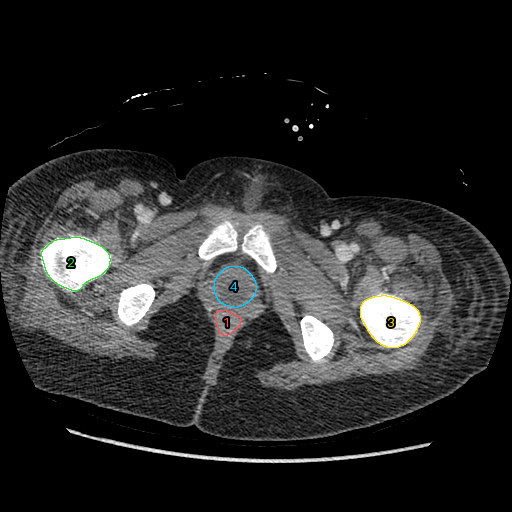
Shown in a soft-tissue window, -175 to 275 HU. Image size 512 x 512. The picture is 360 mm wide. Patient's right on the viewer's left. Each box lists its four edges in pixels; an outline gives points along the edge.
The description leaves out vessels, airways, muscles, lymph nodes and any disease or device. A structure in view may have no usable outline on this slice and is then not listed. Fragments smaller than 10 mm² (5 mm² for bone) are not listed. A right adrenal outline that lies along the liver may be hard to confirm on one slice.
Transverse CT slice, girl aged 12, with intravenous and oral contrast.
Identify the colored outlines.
1: rectum
2: right proximal femur
3: left proximal femur
4: urinary bladder
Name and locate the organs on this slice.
| Structure | Location |
|---|---|
| Urinary bladder | outline (228, 266) (240, 266) (245, 268) (252, 275) (256, 283) (254, 296) (247, 303) (238, 307) (223, 304) (217, 299) (214, 293) (213, 286) (216, 276) |
| Rectum | outline (219, 310) (229, 311) (239, 316) (241, 319) (241, 322) (238, 327) (227, 335) (221, 334) (216, 324) (215, 313) |
| Right proximal femur | outline (70, 237) (84, 238) (102, 246) (108, 252) (110, 258) (108, 268) (101, 275) (87, 281) (76, 291) (54, 282) (47, 274) (41, 256) (42, 249) (53, 240) |
| Left proximal femur | outline (381, 295) (391, 296) (411, 304) (418, 310) (420, 315) (420, 322) (413, 336) (405, 344) (398, 347) (387, 347) (377, 342) (371, 336) (360, 317) (362, 302) (368, 298) |
| Other bones | outline (141, 283) (148, 284) (152, 287) (154, 291) (154, 298) (144, 315) (135, 323) (127, 325) (120, 319) (118, 315) (118, 303) (120, 301) (120, 295) (124, 290); outline (226, 222) (231, 224) (236, 233) (236, 248) (230, 251) (224, 251) (219, 253) (209, 259) (200, 257) (198, 253) (200, 246) (218, 226); outline (255, 226) (260, 226) (268, 239) (269, 245) (276, 262) (276, 267) (272, 272) (269, 272) (263, 268) (252, 256) (242, 249) (245, 235); outline (306, 315) (313, 316) (319, 320) (328, 327) (332, 333) (333, 344) (329, 352) (318, 361) (312, 359) (306, 351) (303, 344) (300, 322) |
| Skin surface | outline (100, 148) (153, 154) (179, 172) (220, 157) (267, 160) (305, 174) (333, 196) (417, 200) (460, 216) (485, 236) (510, 274) (510, 295) (486, 364) (452, 394) (397, 419) (332, 437) (283, 443) (223, 439) (191, 427) (168, 425) (44, 391) (34, 382) (22, 359) (1, 295) (1, 217) (12, 186) (22, 176) (58, 156) |